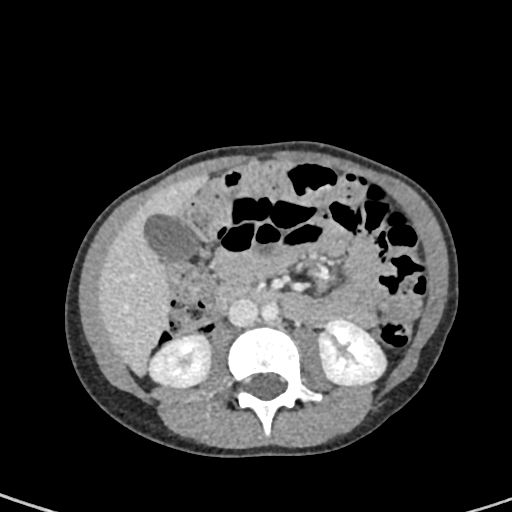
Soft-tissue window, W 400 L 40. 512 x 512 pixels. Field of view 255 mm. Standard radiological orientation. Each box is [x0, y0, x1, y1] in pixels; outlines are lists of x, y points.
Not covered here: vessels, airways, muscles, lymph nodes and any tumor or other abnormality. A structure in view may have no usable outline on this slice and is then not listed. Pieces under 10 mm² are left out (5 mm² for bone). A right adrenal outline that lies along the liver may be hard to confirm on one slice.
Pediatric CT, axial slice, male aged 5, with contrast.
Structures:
- Liver: outline 203,174 207,175 205,183 176,213 151,212 143,222 142,238 163,270 168,305 162,328 149,351 145,372 139,375 118,355 104,327 99,305 102,265 122,228 152,194; about 21.9 cm² on this slice
- Gallbladder: [144, 213, 196, 260]; about 4.7 cm² on this slice
- Right kidney: outline 190,334 202,334 207,339 210,348 208,376 204,380 184,388 163,385 153,379 149,372 152,358 171,342; about 6.5 cm² on this slice
- Large intestine: outline 163,261 170,263 201,262 206,267 215,284 215,303 221,314 211,333 191,331 176,337 162,347 156,344 164,329 170,307 170,290 162,265; outline 267,159 305,161 354,172 382,186 387,195 377,200 364,199 356,204 335,199 326,205 305,205 265,195 236,196 231,200 229,227 218,242 211,244 203,242 177,216 211,178 220,177 231,168; outline 393,210 402,211 415,229 419,237 417,253 427,270 425,304 413,322 409,343 403,349 387,347 371,333 379,324 377,277 382,266 371,236; about 42.4 cm² on this slice
- Small intestine: outline 238,197 268,197 308,207 328,207 334,201 349,206 365,201 390,203 391,210 369,234 379,262 374,275 376,323 366,328 348,317 335,316 324,327 316,327 289,319 282,313 279,293 322,298 344,282 346,276 341,268 348,259 348,252 332,256 322,250 307,250 298,257 295,267 285,273 249,284 222,283 216,268 216,249 232,225 232,203; about 35.0 cm² on this slice
- Duodenum: [217, 286, 276, 308]; about 2.1 cm² on this slice
- Left kidney: outline 335,319 345,319 355,324 377,343 386,362 385,369 378,378 363,385 341,385 326,377 320,359 318,338 328,323; about 8.6 cm² on this slice
- Skeleton: outline 268,328 284,333 293,342 299,356 300,382 307,390 319,394 321,398 305,400 297,397 291,407 285,405 277,407 267,434 255,410 249,406 241,407 238,396 244,392 260,400 269,401 286,391 288,381 274,371 258,371 237,379 230,370 228,357 231,347 242,334 250,330
- Outer skin contour: outline 287,141 328,144 374,160 415,181 435,201 451,232 458,269 457,307 439,357 420,389 406,404 365,436 331,451 295,456 215,457 181,451 143,437 116,421 93,400 72,364 64,315 68,281 78,249 91,225 111,202 176,162 214,148